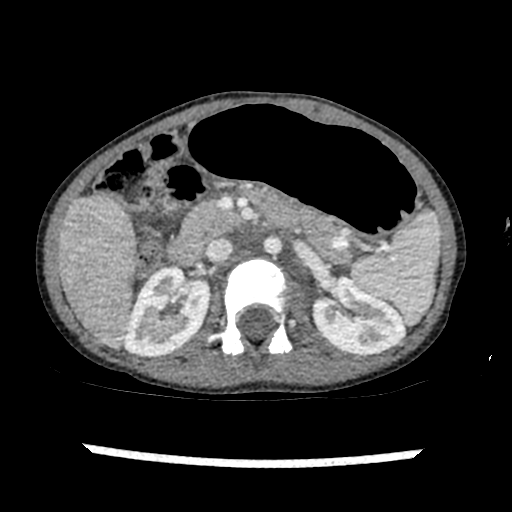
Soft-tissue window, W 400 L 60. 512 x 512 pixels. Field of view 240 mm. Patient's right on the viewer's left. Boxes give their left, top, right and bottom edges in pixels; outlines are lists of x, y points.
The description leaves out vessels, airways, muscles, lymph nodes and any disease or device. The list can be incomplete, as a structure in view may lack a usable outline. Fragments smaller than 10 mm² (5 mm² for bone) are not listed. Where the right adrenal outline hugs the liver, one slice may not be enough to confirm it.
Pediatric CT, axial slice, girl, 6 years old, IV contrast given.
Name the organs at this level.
Vertebral canal, liver, spleen, stomach, pancreas, duodenum, small bowel, large bowel, right kidney and left kidney.
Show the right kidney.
Outline (166, 266) (177, 266) (188, 280) (208, 281) (210, 302) (207, 313) (197, 332) (177, 349) (156, 356) (134, 355) (124, 348) (132, 308) (147, 280).
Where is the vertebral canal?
At left=238, top=304, right=275, bottom=336.
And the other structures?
Liver: outline (90, 194) (105, 194) (121, 206) (131, 224) (135, 241) (133, 299) (118, 349) (103, 343) (80, 322) (66, 298) (60, 276) (58, 243) (66, 210) (72, 200)
Spleen: outline (424, 208) (430, 208) (436, 214) (440, 231) (435, 290) (426, 313) (416, 324) (408, 326) (389, 299) (367, 291) (353, 279) (351, 267) (366, 254) (387, 252) (392, 246) (394, 234)
Stomach: outline (248, 101) (284, 104) (325, 120) (361, 127) (382, 139) (400, 155) (417, 180) (420, 198) (413, 216) (389, 235) (369, 238) (271, 189) (250, 182) (219, 179) (204, 172) (185, 150) (189, 125) (205, 114)
Pancreas: left=180, top=200, right=240, bottom=238; outline (254, 186) (269, 190) (331, 221) (338, 230) (338, 234) (331, 243) (337, 250) (350, 249) (351, 261) (342, 264) (321, 256) (298, 227) (270, 227) (266, 222) (265, 213) (242, 193) (243, 187)
Duodenum: left=169, top=236, right=210, bottom=267
Small bowel: left=154, top=161, right=209, bottom=211
Large bowel: outline (168, 129) (178, 131) (183, 152) (154, 168) (153, 179) (157, 193) (146, 208) (138, 212) (130, 212) (108, 193) (92, 191) (93, 179) (121, 151) (138, 140); left=137, top=232, right=164, bottom=281
Left kidney: outline (343, 275) (365, 293) (389, 304) (397, 311) (405, 326) (406, 334) (403, 340) (378, 353) (354, 354) (342, 351) (322, 335) (313, 318) (313, 304) (324, 298) (336, 300) (336, 282)
Bone: outline (250, 260) (265, 260) (276, 266) (281, 272) (284, 282) (284, 287) (279, 295) (282, 301) (281, 308) (276, 310) (265, 303) (254, 302) (239, 310) (235, 317) (235, 325) (243, 349) (237, 354) (231, 354) (224, 351) (219, 336) (225, 330) (228, 321) (225, 293) (232, 271) (238, 265); left=269, top=326, right=290, bottom=353
Body surface (skin): outline (230, 92) (306, 95) (334, 102) (404, 140) (427, 160) (447, 186) (463, 227) (464, 266) (443, 328) (434, 341) (406, 365) (371, 381) (334, 391) (235, 395) (188, 393) (149, 385) (91, 361) (66, 340) (52, 321) (37, 282) (36, 240) (46, 206) (60, 184) (85, 159) (135, 126) (186, 102)